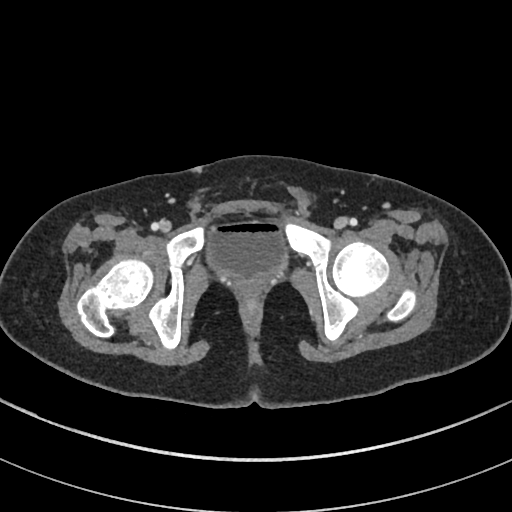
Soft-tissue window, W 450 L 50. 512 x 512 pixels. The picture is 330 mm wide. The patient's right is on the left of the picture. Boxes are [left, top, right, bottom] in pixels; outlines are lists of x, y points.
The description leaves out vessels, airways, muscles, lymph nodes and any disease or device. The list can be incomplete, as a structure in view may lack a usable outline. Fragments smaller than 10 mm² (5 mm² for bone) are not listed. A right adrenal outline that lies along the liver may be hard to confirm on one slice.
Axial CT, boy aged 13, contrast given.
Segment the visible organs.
Urinary bladder: outline 246,221 276,223 281,229 287,248 287,258 281,267 253,280 239,279 220,273 213,269 206,259 208,235 213,226
Rectum: [244, 296, 258, 314]
Prostate: [240, 281, 260, 295]
Gonad (testis): [287, 186, 306, 198]
Right proximal femur: outline 127,260 140,261 149,268 152,276 151,286 143,299 135,305 108,307 105,310 105,315 114,331 109,336 99,336 93,333 82,321 78,311 78,302 84,293 95,287 114,266
Left proximal femur: [333, 243, 388, 296]; outline 407,290 413,292 414,295 414,302 410,311 399,319 391,319 388,316 388,314
Other bones: outline 198,227 203,230 203,244 200,249 189,254 179,267 183,279 180,340 175,347 167,348 162,343 149,314 157,302 169,295 172,288 172,272 170,270 171,264 167,245 177,235; outline 288,224 311,230 329,241 325,269 327,282 335,291 350,300 357,308 356,314 346,323 341,333 334,340 329,339 324,331 324,314 317,286 316,267 307,254 298,252 290,245 286,234 286,226
Skin surface: outline 254,154 298,158 392,178 461,210 488,236 510,266 510,332 488,355 463,369 402,385 378,395 307,407 246,405 230,409 207,409 105,391 46,365 1,332 1,266 28,229 51,208 72,196 133,178